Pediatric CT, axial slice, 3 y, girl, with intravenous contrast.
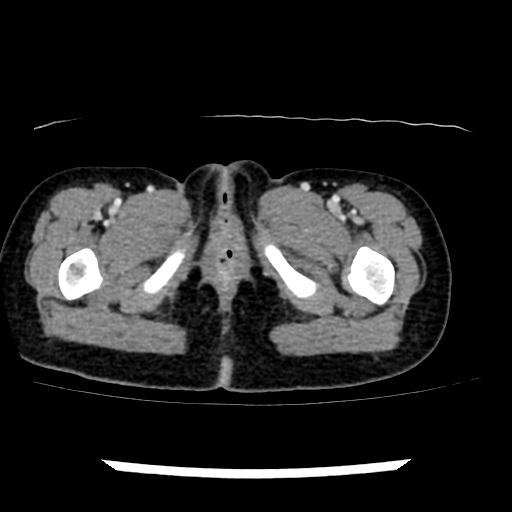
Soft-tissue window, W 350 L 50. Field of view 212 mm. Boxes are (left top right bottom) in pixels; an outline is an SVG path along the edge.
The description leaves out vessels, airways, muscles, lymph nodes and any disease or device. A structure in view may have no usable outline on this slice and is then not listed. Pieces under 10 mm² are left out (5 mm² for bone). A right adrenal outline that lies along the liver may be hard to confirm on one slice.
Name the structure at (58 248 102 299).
Right proximal femur.
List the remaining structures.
Left proximal femur: (349 246 394 304)
Other bones: outline M176 253H179L181 255V260L173 273L166 282L156 291H148L145 288L146 282L168 258Z; outline M271 246L280 252L284 259L292 268L314 284L315 288L311 294L306 296H299L289 288L266 254L267 248Z
Skin surface: outline M234 161L253 162L281 173L322 167L364 170L397 179L421 196L441 229L451 270V295L445 327L424 359L399 375L358 387L250 395L157 391L109 385L46 369L22 353L1 305L4 301L0 271L1 234L36 186L56 173L76 167L139 166L178 175L205 165Z